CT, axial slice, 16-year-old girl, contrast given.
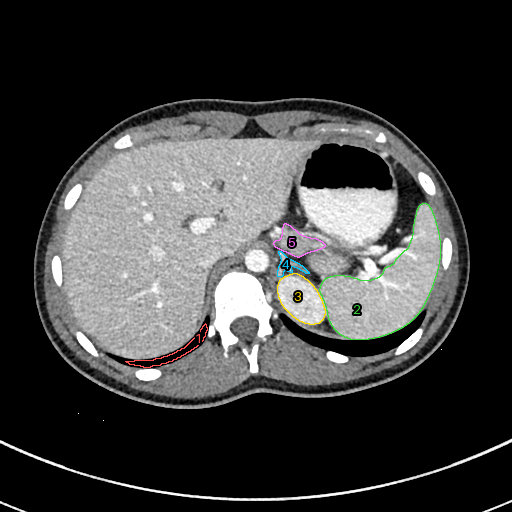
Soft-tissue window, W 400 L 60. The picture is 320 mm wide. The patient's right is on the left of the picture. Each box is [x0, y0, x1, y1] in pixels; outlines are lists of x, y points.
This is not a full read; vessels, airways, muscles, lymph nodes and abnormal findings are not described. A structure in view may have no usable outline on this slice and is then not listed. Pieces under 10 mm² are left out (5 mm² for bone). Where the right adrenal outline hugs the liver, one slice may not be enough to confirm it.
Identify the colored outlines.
1: right lung
2: spleen
3: left kidney
4: left adrenal gland
5: pancreas
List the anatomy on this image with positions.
Liver: outline 244,138 318,140 297,165 283,215 250,244 211,265 203,287 197,325 183,345 150,358 126,357 98,346 84,332 72,312 62,263 66,227 90,180 108,160 144,144 178,139; 138.6 cm²
Right lung: outline 205,323 207,330 203,340 196,347 172,361 162,363 160,365 153,365 150,367 129,364 125,361 152,360 155,358 160,358 171,354 183,348 200,331 200,329; 2.7 cm²
Spinal canal: outline 242,317 252,317 256,319 258,323 256,334 249,341 245,341 236,336 230,329 231,323 234,320
Pancreas: outline 284,223 290,225 304,236 316,238 322,241 325,244 325,246 320,249 308,252 299,257 275,247 273,242 281,237 282,227; 3.7 cm²
Left adrenal gland: outline 278,251 281,251 288,258 302,265 309,273 305,273 298,268 292,266 292,272 285,270 282,276 277,276 277,270 281,260; 1.4 cm²
Left kidney: outline 292,273 297,273 303,276 317,290 325,309 324,317 319,323 309,324 299,321 281,304 277,293 278,282 284,276; 6.9 cm²
Left lung: outline 420,316 421,321 416,329 398,345 371,355 348,355 314,345 297,335 284,322 284,318 287,318 300,328 312,334 324,338 330,338 332,340 376,340 398,332; 6.8 cm²
Stomach: outline 322,141 366,146 380,154 392,169 397,191 395,215 385,234 369,246 346,249 338,245 309,220 302,208 296,190 296,172 301,160; outline 328,247 336,248 346,252 351,257 351,267 346,271 332,275 319,275 313,272 306,264 306,257 309,254; 37.7 cm²
Spleen: outline 422,203 431,208 440,239 439,265 423,307 409,323 379,337 350,339 339,334 328,319 319,291 322,281 334,275 360,280 378,277 408,247 416,210; 31.5 cm²
Bones: outline 55,256 57,256 60,259 62,267 62,281 60,285 56,283 51,268 51,262; outline 77,184 81,186 80,194 75,203 70,208 66,209 64,206 65,197 69,191; [76, 332, 97, 356]; [115, 135, 131, 148]; outline 141,369 157,369 159,370 160,375 153,380 142,380 138,378 135,374 138,370; outline 233,271 250,274 260,283 266,301 272,309 268,320 271,333 265,335 264,339 258,336 258,320 249,315 238,316 229,324 229,330 238,340 229,345 226,350 222,344 220,333 215,328 211,336 208,333 215,320 214,293 216,287 226,274; [243, 344, 257, 372]; [326, 351, 347, 363]; [376, 133, 385, 142]; outline 419,329 421,329 422,331 419,339 410,348 404,352 397,354 396,350 398,347; [418, 172, 435, 194]; outline 445,238 447,238 451,242 452,246 450,261 446,268 444,268 442,264 441,252 442,244
Skin surface: outline 197,98 247,101 319,98 344,102 389,122 430,160 446,182 461,214 469,249 469,275 453,326 427,358 395,379 352,393 329,397 257,393 212,407 178,409 143,403 110,391 81,374 57,351 42,325 34,293 36,241 54,191 70,167 124,119 154,106